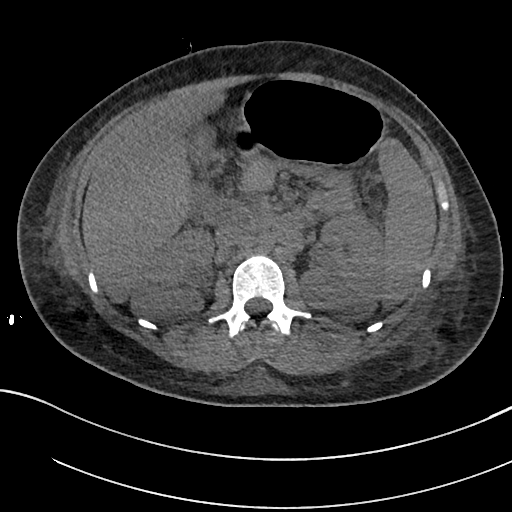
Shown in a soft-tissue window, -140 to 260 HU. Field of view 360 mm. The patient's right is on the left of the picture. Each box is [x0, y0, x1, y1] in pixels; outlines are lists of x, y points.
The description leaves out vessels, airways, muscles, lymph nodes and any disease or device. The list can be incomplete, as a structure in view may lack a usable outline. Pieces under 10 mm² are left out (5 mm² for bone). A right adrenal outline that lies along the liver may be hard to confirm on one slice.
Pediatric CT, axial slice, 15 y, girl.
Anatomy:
- Liver: outline 210,90 221,90 226,97 221,107 197,121 187,133 186,154 192,169 187,216 170,239 139,270 128,296 123,301 112,303 96,276 84,240 82,220 90,179 109,146 140,117 174,99
- Right kidney: outline 198,225 211,232 214,248 211,262 213,278 202,312 192,319 175,324 136,316 131,308 131,297 143,269 181,232
- Gallbladder: outline 202,123 210,124 214,128 215,144 211,152 207,171 202,178 198,178 194,172 188,154 187,143 192,128
- Duodenum: outline 194,180 208,182 217,196 223,199 229,199 242,211 256,212 265,216 278,214 285,220 277,221 273,226 258,233 249,233 238,226 211,225 191,213
- Stomach: outline 273,78 324,84 375,104 384,116 379,142 363,160 350,166 297,163 265,153 249,158 241,156 234,146 232,134 245,122 243,104 255,87
- Small intestine: outline 264,155 289,164 353,170 353,194 357,212 325,217 296,229 281,229 277,224 287,220 284,214 304,205 316,190 318,183 315,180 299,178 289,169 283,169 275,176 275,188 272,191 240,191 238,186 242,165 247,160
- Spinal canal: outline 253,298 262,298 269,301 271,304 271,309 267,313 260,315 253,315 248,313 244,307 245,304
- Left kidney: outline 348,216 358,216 372,223 381,235 384,250 379,301 368,318 357,322 347,322 312,308 302,297 299,283 300,275 309,263 309,251 321,237 322,225 328,220
- Spleen: outline 388,138 398,140 423,170 435,203 435,227 429,253 410,293 400,303 386,307 382,298 389,198 379,150
- Bones: [89, 274, 97, 291]; [139, 319, 155, 328]; outline 253,256 266,257 277,265 283,280 284,304 291,310 310,316 294,315 291,318 288,333 283,333 269,320 268,315 273,309 273,304 260,294 250,297 244,303 244,311 249,317 242,322 243,327 232,336 225,318 209,321 224,314 232,307 234,273 242,263; [368, 322, 381, 331]; [422, 270, 429, 286]; [439, 183, 448, 209]
- Skin surface: outline 264,40 297,40 342,50 396,78 453,136 487,197 497,224 503,257 503,281 495,314 477,346 452,371 418,391 372,403 338,407 217,407 183,401 115,377 69,351 42,322 28,296 16,244 18,214 26,187 52,145 93,106 138,76 193,52